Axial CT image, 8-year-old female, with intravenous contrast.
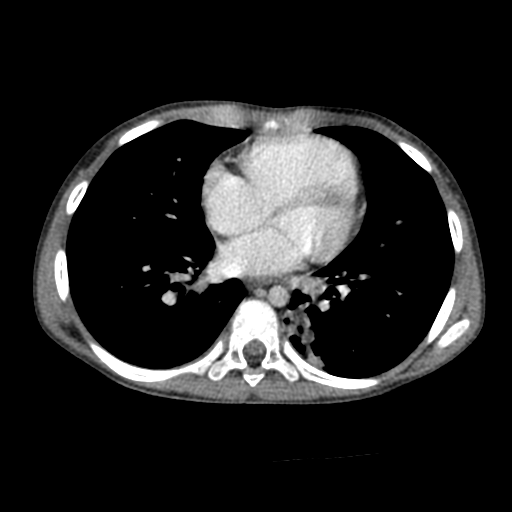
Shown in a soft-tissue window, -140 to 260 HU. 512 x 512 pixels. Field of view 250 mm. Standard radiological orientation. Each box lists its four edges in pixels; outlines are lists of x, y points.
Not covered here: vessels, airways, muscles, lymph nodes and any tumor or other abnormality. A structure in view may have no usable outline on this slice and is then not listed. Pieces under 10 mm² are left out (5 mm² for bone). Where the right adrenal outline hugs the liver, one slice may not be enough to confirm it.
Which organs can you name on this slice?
Right lung, heart, vertebral canal, esophagus and left lung.
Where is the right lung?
Outline (179, 120) (241, 130) (246, 135) (222, 149) (201, 177) (199, 207) (205, 227) (213, 239) (211, 256) (200, 266) (191, 256) (182, 255) (188, 264) (183, 271) (164, 269) (162, 273) (167, 277) (168, 286) (159, 299) (168, 307) (178, 303) (180, 295) (170, 288) (171, 284) (183, 287) (184, 297) (191, 292) (198, 297) (213, 284) (233, 279) (241, 283) (244, 293) (215, 338) (198, 355) (170, 367) (147, 367) (127, 361) (107, 349) (86, 326) (72, 297) (66, 246) (74, 214) (107, 160) (125, 144); area 68.6 cm².
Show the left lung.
At left=290, top=291, right=307, bottom=307; left=293, top=338, right=301, bottom=349; outline (340, 126) (364, 128) (380, 134) (430, 176) (445, 210) (453, 247) (449, 285) (426, 333) (398, 363) (364, 377) (335, 375) (327, 369) (322, 357) (312, 347) (316, 333) (307, 311) (315, 307) (326, 312) (333, 300) (346, 300) (352, 291) (352, 283) (376, 278) (364, 271) (350, 277) (343, 269) (334, 276) (342, 281) (332, 282) (328, 275) (318, 273) (355, 240) (368, 211) (367, 172) (360, 158) (339, 139) (321, 131); left=326, top=288, right=333, bottom=296; area 51.9 cm².
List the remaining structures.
- Heart: outline (285, 133) (324, 136) (353, 155) (365, 183) (363, 222) (354, 239) (318, 267) (279, 277) (243, 275) (228, 267) (214, 247) (202, 209) (204, 177) (215, 158) (243, 140); area 46.4 cm²
- Vertebral canal: left=245, top=339, right=265, bottom=355
- Esophagus: left=245, top=279, right=262, bottom=296
- Bone: left=54, top=251, right=68, bottom=298; left=67, top=182, right=86, bottom=212; outline (93, 346) (97, 346) (116, 359) (137, 368) (148, 370) (181, 371) (160, 381) (146, 382) (133, 380) (120, 375) (102, 361) (95, 353); left=120, top=120, right=157, bottom=143; outline (220, 341) (222, 344) (220, 353) (210, 362) (201, 373) (185, 369) (188, 366) (204, 358); outline (249, 301) (262, 302) (272, 309) (279, 354) (288, 364) (293, 362) (284, 351) (286, 342) (305, 362) (318, 370) (339, 378) (373, 380) (375, 383) (362, 388) (338, 388) (309, 379) (299, 370) (297, 377) (290, 380) (278, 369) (262, 366) (266, 356) (266, 346) (255, 337) (243, 345) (242, 355) (246, 362) (244, 368) (230, 368) (221, 378) (212, 379) (208, 372) (212, 365) (220, 362) (228, 352) (234, 320) (242, 306); left=244, top=374, right=263, bottom=386; left=400, top=143, right=430, bottom=170; outline (451, 290) (454, 291) (454, 302) (452, 309) (440, 332) (433, 339) (429, 340) (430, 331) (434, 321) (444, 300); left=438, top=319, right=469, bottom=346; left=448, top=211, right=462, bottom=250
- Body surface (skin): outline (195, 100) (355, 109) (385, 118) (427, 145) (459, 186) (477, 235) (485, 284) (485, 310) (482, 325) (473, 341) (450, 362) (413, 383) (363, 399) (326, 404) (205, 403) (150, 395) (105, 377) (56, 343) (36, 315) (32, 281) (40, 232) (60, 186) (80, 158) (120, 124) (160, 106)